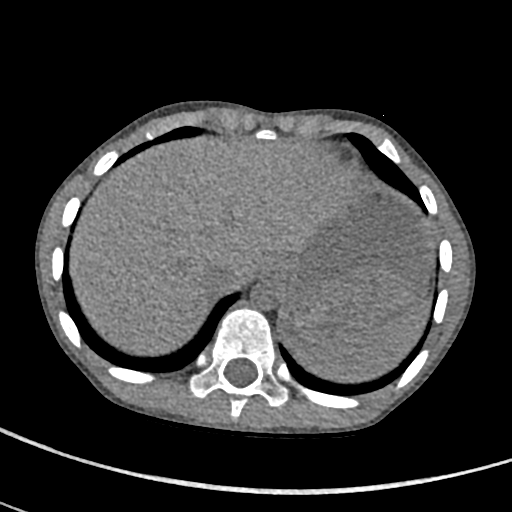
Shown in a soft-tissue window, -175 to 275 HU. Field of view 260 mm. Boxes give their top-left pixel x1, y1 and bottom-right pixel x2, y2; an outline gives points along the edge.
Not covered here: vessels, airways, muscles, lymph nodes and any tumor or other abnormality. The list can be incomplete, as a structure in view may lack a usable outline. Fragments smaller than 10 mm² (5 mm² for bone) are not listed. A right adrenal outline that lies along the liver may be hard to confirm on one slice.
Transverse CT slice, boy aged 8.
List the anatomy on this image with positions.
Spinal canal at x1=225 y1=359 x2=256 y2=387. Right lung at outline [66, 271, 79, 308, 96, 334, 119, 352, 140, 358, 155, 358, 177, 351, 198, 333, 221, 299, 232, 294, 236, 294, 237, 298, 224, 312, 210, 340, 192, 361, 174, 371, 141, 371, 112, 363, 86, 343, 66, 306, 62, 283]; outline [184, 126, 191, 126, 197, 128, 200, 130, 200, 132, 190, 137, 181, 137, 177, 139, 171, 139, 168, 141, 152, 143, 144, 149, 120, 161, 120, 159, 132, 149, 145, 143, 150, 143, 164, 134]; about 10.2 cm² on this slice. Left lung at outline [418, 344, 420, 345, 415, 356, 396, 378, 382, 387, 354, 395, 325, 393, 303, 385, 292, 375, 281, 353, 281, 348, 283, 347, 295, 362, 305, 371, 322, 380, 337, 384, 360, 384, 376, 380, 392, 371]; outline [350, 133, 360, 134, 368, 139, 382, 154, 402, 171, 417, 189, 422, 202, 420, 206, 406, 194, 389, 185, 373, 172, 358, 149, 348, 138]; about 8.4 cm² on this slice. The heart is at x1=310 y1=140 x2=361 y2=178; about 3.7 cm² on this slice. The liver is at outline [196, 137, 302, 144, 327, 172, 359, 182, 362, 186, 338, 212, 280, 258, 270, 271, 234, 285, 217, 296, 198, 328, 180, 348, 161, 356, 131, 355, 103, 339, 78, 304, 68, 267, 72, 234, 89, 197, 115, 167, 159, 144]; about 103.2 cm² on this slice. Spleen: outline [428, 298, 431, 298, 430, 308, 415, 344, 392, 368, 365, 381, 337, 382, 313, 373, 293, 354, 284, 338, 287, 334, 337, 337, 364, 332, 385, 324]; about 15.3 cm² on this slice. Stomach: outline [370, 187, 385, 187, 401, 193, 424, 216, 433, 246, 432, 276, 427, 295, 395, 316, 357, 331, 338, 335, 281, 331, 277, 318, 279, 292, 276, 274, 279, 265, 348, 208, 364, 188]; about 43.6 cm² on this slice. Skeleton at x1=52 y1=248 x2=63 y2=279; outline [60, 312, 65, 313, 74, 323, 79, 336, 79, 346, 75, 345, 66, 335, 60, 323]; x1=62 y1=198 x2=79 y2=226; x1=94 y1=152 x2=117 y2=175; x1=109 y1=367 x2=152 y2=383; outline [244, 309, 260, 314, 269, 327, 274, 356, 271, 373, 286, 390, 287, 396, 286, 400, 277, 406, 270, 405, 259, 393, 229, 393, 218, 387, 199, 397, 190, 387, 192, 378, 212, 364, 213, 349, 225, 318, 236, 310] with a hole [239, 356, 249, 358, 258, 370, 257, 379, 244, 388, 234, 387, 222, 373, 226, 363, 231, 358]; x1=231 y1=399 x2=246 y2=416; x1=256 y1=130 x2=275 y2=139; x1=278 y1=364 x2=289 y2=379; outline [302, 388, 323, 394, 349, 398, 355, 400, 357, 404, 352, 407, 346, 408, 324, 406, 312, 401, 302, 391]; x1=379 y1=139 x2=399 y2=162; outline [425, 350, 427, 351, 427, 357, 418, 372, 406, 384, 398, 387, 398, 384, 407, 368, 416, 357]; x1=420 y1=186 x2=436 y2=213; x1=434 y1=290 x2=447 y2=322; x1=439 y1=240 x2=452 y2=271. Outer skin contour at outline [201, 100, 230, 102, 275, 112, 338, 109, 372, 117, 393, 129, 417, 152, 457, 209, 469, 235, 475, 261, 469, 309, 455, 339, 430, 375, 377, 422, 340, 433, 265, 437, 151, 417, 126, 409, 105, 397, 56, 339, 42, 306, 35, 268, 38, 227, 54, 192, 90, 153, 134, 120, 163, 106].